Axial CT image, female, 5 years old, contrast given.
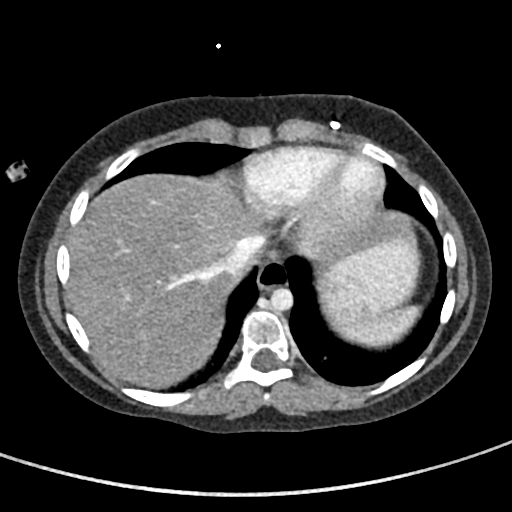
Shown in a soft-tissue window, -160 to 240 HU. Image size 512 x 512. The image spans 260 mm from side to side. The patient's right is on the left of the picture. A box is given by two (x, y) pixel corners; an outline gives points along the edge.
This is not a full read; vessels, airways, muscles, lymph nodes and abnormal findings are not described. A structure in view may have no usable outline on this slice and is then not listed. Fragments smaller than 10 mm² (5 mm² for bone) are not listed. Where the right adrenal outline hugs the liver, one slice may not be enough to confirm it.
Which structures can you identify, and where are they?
The liver is at outline (226, 169) (236, 172) (241, 199) (265, 231) (263, 247) (228, 293) (221, 334) (205, 362) (166, 389) (128, 383) (101, 362) (76, 313) (70, 282) (70, 248) (74, 231) (98, 195) (126, 180) (146, 174) (210, 177); outline (373, 212) (384, 212) (406, 218) (411, 226) (412, 234) (406, 237) (385, 239) (356, 249) (334, 260) (318, 272) (315, 267) (316, 256). The right lung is at outline (188, 142) (224, 144) (242, 148) (246, 153) (239, 159) (207, 173) (148, 172) (116, 180) (116, 177) (137, 158) (158, 148); outline (252, 275) (254, 276) (257, 287) (257, 298) (243, 317) (239, 333) (221, 365) (215, 371) (204, 377) (223, 336) (227, 323) (227, 308) (230, 297) (239, 285). Heart at outline (293, 144) (357, 152) (377, 161) (383, 173) (383, 190) (376, 205) (351, 228) (313, 254) (294, 249) (262, 223) (246, 204) (240, 188) (238, 165) (244, 157). The spinal canal is at (253, 349)-(277, 372). The esophagus is at (258, 260)-(287, 288). Left lung: outline (291, 259) (302, 261) (309, 269) (319, 313) (327, 329) (342, 342) (369, 353) (391, 350) (412, 333) (432, 301) (441, 278) (445, 294) (431, 339) (410, 363) (380, 381) (343, 385) (326, 379) (305, 359) (290, 331) (294, 296) (288, 283) (277, 283) (272, 278) (274, 266) (283, 266); outline (388, 168) (394, 170) (417, 193) (431, 218) (433, 223) (433, 232) (411, 214) (400, 209) (388, 207) (386, 205) (384, 193) (387, 186) (386, 170). Stomach: outline (402, 238) (413, 240) (420, 253) (419, 274) (410, 300) (335, 330) (320, 307) (316, 278) (349, 254) (380, 242). Spleen: outline (417, 305) (421, 306) (421, 313) (416, 321) (399, 338) (387, 344) (365, 345) (357, 343) (347, 339) (339, 331) (343, 326) (384, 312). The skeleton is at (57, 246)-(69, 282); outline (68, 314) (73, 316) (82, 327) (88, 340) (87, 350) (81, 347) (72, 334) (66, 318); (70, 192)-(87, 224); (107, 150)-(136, 177); outline (125, 389) (145, 390) (162, 394) (189, 394) (189, 396) (183, 401) (176, 404) (170, 406) (160, 406) (135, 399) (125, 393) (123, 391); outline (254, 312) (268, 312) (277, 318) (287, 343) (286, 350) (288, 356) (283, 360) (269, 347) (261, 347) (253, 354) (250, 366) (254, 370) (263, 373) (288, 369) (291, 371) (291, 375) (268, 385) (259, 384) (253, 380) (241, 380) (226, 387) (224, 384) (226, 376) (238, 367) (244, 354) (242, 349) (244, 343) (244, 323); (362, 144)-(395, 166); outline (421, 359) (424, 361) (421, 366) (408, 378) (386, 390) (378, 393) (372, 393) (374, 390) (378, 389) (391, 376); (420, 186)-(437, 216); (441, 291)-(454, 322); (444, 234)-(456, 266). Outer skin contour at outline (291, 93) (354, 96) (393, 110) (430, 145) (467, 195) (485, 233) (492, 278) (485, 323) (462, 367) (435, 394) (406, 411) (370, 423) (311, 431) (205, 432) (119, 413) (77, 392) (41, 353) (26, 324) (18, 294) (18, 262) (24, 235) (42, 194) (55, 174) (96, 132) (139, 108) (201, 95).